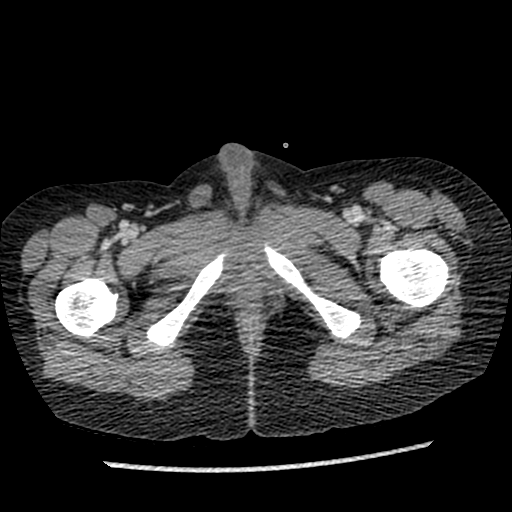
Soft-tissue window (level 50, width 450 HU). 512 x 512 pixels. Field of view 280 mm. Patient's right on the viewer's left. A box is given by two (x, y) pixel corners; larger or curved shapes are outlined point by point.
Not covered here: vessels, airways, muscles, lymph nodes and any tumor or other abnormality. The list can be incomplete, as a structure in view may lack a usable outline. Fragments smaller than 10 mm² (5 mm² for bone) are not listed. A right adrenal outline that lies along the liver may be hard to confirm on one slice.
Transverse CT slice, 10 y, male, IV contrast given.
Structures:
[{"structure": "prostate gland", "location": ["(232, 267)-(257, 290)"]},
{"structure": "bone", "location": ["outline (83, 278) (101, 278) (109, 291) (117, 294) (115, 315) (110, 321) (98, 328) (93, 335) (88, 337) (68, 330) (60, 322) (55, 311) (55, 301) (58, 294) (64, 288) (81, 282)", "outline (219, 256) (222, 257) (223, 261) (222, 269) (218, 277) (189, 312) (173, 341) (168, 346) (157, 348) (155, 343) (150, 341) (147, 336) (149, 328) (165, 317) (183, 301) (201, 270)", "outline (267, 246) (283, 255) (291, 262) (298, 271) (303, 282) (304, 288) (295, 286) (288, 282) (271, 266) (265, 251)", "outline (306, 291) (326, 300) (329, 300) (349, 311) (355, 312) (359, 315) (359, 326) (345, 338) (338, 337) (331, 332) (332, 331) (308, 297)", "outline (406, 249) (426, 249) (438, 255) (448, 268) (448, 277) (444, 289) (438, 297) (424, 306) (410, 306) (409, 303) (393, 295) (380, 279) (381, 259) (390, 252)"]},
{"structure": "body surface (skin)", "location": ["outline (231, 144) (306, 168) (347, 160) (402, 156) (430, 158) (452, 166) (481, 187) (510, 220) (511, 239) (510, 298) (482, 371) (449, 395) (404, 418) (298, 439) (245, 436) (231, 440) (193, 438) (151, 442) (85, 431) (60, 419) (38, 390) (22, 359) (1, 298) (1, 221) (22, 201) (45, 188) (123, 180) (164, 182)"]}]